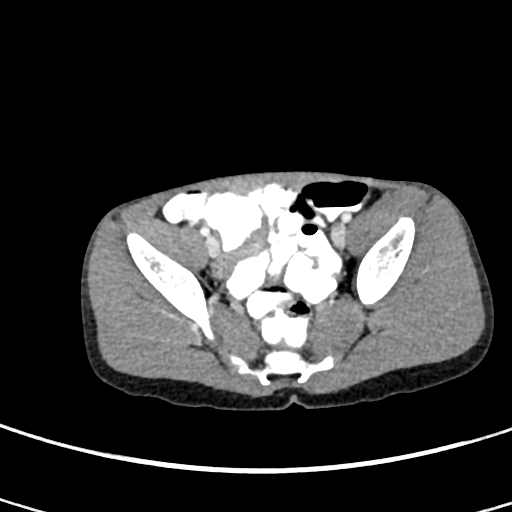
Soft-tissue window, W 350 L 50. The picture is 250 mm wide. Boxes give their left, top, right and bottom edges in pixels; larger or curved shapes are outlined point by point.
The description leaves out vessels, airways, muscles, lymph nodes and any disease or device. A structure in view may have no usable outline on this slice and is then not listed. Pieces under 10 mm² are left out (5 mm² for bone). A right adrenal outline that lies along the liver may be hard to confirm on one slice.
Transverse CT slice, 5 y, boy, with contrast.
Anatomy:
Small intestine: outline (270, 183) (298, 185) (295, 199) (286, 205) (289, 213) (301, 217) (295, 235) (296, 245) (277, 281) (260, 285) (245, 297) (235, 297) (221, 280) (212, 275) (211, 263) (222, 251) (219, 233) (203, 222) (191, 225) (184, 219) (170, 217) (167, 202) (176, 194) (192, 188) (245, 195). Large intestine: outline (164, 202) (166, 203) (166, 215) (169, 218) (178, 220) (180, 222) (172, 223) (164, 217) (161, 210); outline (347, 178) (366, 182) (369, 195) (359, 210) (341, 211) (324, 230) (342, 259) (338, 286) (315, 305) (296, 297) (258, 320) (253, 319) (246, 310) (245, 299) (258, 288) (280, 281) (286, 262) (298, 245) (297, 233) (303, 218) (298, 212) (290, 212) (288, 205) (297, 198) (299, 189) (312, 181). Rectum at left=261, top=299, right=312, bottom=349. The bones are at outline (131, 233) (136, 233) (142, 237) (151, 246) (194, 276) (203, 292) (211, 338) (193, 319) (171, 303) (142, 273) (128, 246) (127, 237); outline (273, 352) (290, 352) (296, 354) (299, 359) (307, 365) (316, 365) (329, 356) (332, 358) (333, 364) (328, 369) (314, 371) (304, 382) (298, 381) (302, 375) (299, 371) (290, 373) (270, 371) (265, 375) (269, 383) (264, 385) (255, 373) (241, 373) (239, 371) (240, 366) (234, 363) (231, 358) (233, 356) (239, 358) (252, 372) (261, 372) (269, 366) (266, 361) (266, 357); outline (402, 217) (410, 218) (414, 225) (412, 246) (406, 262) (401, 273) (387, 292) (373, 303) (366, 304) (360, 299) (357, 290) (357, 274) (360, 264) (370, 249). Skin surface: outline (256, 170) (307, 170) (328, 175) (409, 180) (426, 184) (444, 194) (463, 215) (489, 282) (493, 300) (493, 333) (482, 359) (464, 375) (434, 387) (325, 409) (227, 411) (184, 407) (132, 395) (103, 381) (88, 359) (80, 313) (82, 263) (97, 224) (113, 208) (134, 198) (196, 180).